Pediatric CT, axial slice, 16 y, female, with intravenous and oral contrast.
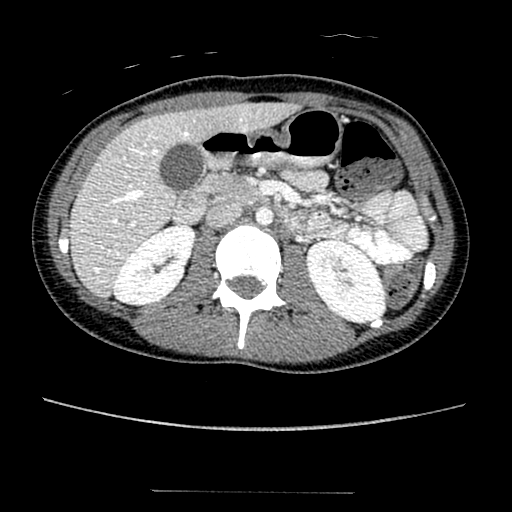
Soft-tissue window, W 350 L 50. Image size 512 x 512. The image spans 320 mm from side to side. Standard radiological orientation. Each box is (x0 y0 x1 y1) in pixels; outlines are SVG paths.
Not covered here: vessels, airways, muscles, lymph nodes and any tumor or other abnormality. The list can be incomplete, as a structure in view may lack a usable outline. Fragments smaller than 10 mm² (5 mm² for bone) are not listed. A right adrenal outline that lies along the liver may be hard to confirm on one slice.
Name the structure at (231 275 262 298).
Spinal canal.
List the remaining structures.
- Liver: outline M260 102L290 103L299 107L262 128L219 129L196 140L181 138L170 143L159 155L155 166L159 185L175 196L168 220L125 257L106 297L101 298L87 289L72 264L70 217L86 176L108 143L125 128L161 114Z; about 57.9 cm² on this slice
- Right kidney: outline M173 225L188 226L194 231L193 244L178 284L165 297L152 304H129L120 301L114 294L113 286L122 265L145 240Z; about 16.8 cm² on this slice
- Gallbladder: (158 141 204 191); about 7.5 cm² on this slice
- Duodenum: (172 188 208 222); (201 131 250 168); (278 210 305 233); about 11.9 cm² on this slice
- Pancreas: (201 172 269 204); about 5.9 cm² on this slice
- Stomach: outline M308 109L327 110L339 122L340 141L331 160L321 167L311 169L272 168L259 164L252 150L254 135L263 129L279 131L293 116Z; about 16.1 cm² on this slice
- Small intestine: outline M304 170L325 172L329 177L326 186L351 202L371 198L389 189L407 190L427 227L428 245L409 258L378 264L346 239H309L306 234L308 217L315 210L358 226H372L374 221L327 194L304 192L280 175L283 171Z; about 24.9 cm² on this slice
- Left kidney: outline M329 239L351 244L377 271L385 297V309L380 316L367 322L345 319L336 314L316 291L307 269V253L315 243Z; about 18.7 cm² on this slice
- Large intestine: outline M353 119H362L370 123L393 148L405 167V176L400 184L355 199L347 197L340 191L337 175L342 133L344 125Z; (380 257 424 309); about 21.4 cm² on this slice
- Skeleton: (59 240 67 251); outline M239 226L256 228L273 240L279 252L280 264L275 290L282 301L280 305L257 309L250 314L241 347L238 345L239 312L234 307H225L214 296L222 280L216 265V250L221 240Z with a hole M239 274L255 275L265 284V289L251 299L241 298L225 284L227 278Z; (372 319 381 327); (424 264 435 288)
- Outer skin contour: outline M216 74H305L347 82L392 101L421 126L453 179L469 232L467 266L459 291L444 315L422 337L384 359L352 369L317 374L281 373L236 363H182L126 351L90 335L57 306L34 260L32 218L42 184L59 155L83 127L108 109L167 84Z